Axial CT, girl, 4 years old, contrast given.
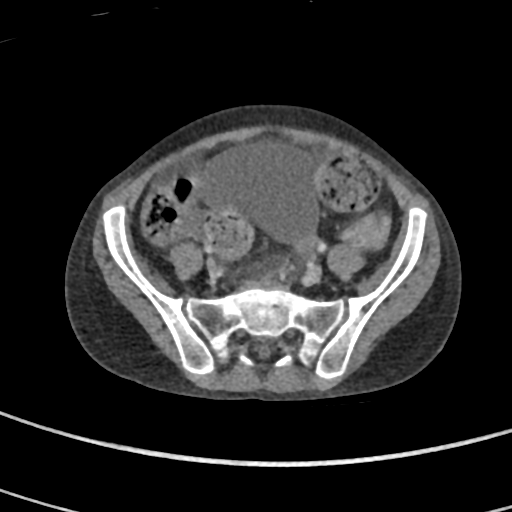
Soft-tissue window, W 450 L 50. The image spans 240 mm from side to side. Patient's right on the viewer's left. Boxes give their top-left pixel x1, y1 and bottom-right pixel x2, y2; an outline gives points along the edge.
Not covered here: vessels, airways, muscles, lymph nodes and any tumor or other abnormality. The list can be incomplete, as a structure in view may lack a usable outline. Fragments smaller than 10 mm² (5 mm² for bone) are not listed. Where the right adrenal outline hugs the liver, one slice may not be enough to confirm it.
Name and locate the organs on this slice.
- Large intestine: outline [195, 152, 200, 153, 204, 160, 200, 192, 203, 207, 213, 214, 230, 207, 253, 228, 253, 243, 240, 257, 219, 257, 192, 237, 156, 245, 142, 233, 140, 211, 150, 183, 163, 167]; outline [337, 152, 365, 160, 377, 174, 379, 196, 373, 205, 377, 209, 387, 208, 391, 213, 387, 241, 378, 251, 370, 252, 341, 241, 336, 233, 353, 215, 337, 213, 314, 189, 318, 165]
- Urinary bladder: outline [256, 139, 287, 142, 313, 161, 313, 174, 307, 185, 321, 203, 323, 220, 311, 235, 297, 244, 289, 245, 273, 239, 228, 203, 215, 212, 203, 202, 204, 169, 208, 159, 221, 150]
- Bones: outline [117, 206, 122, 206, 124, 209, 123, 223, 126, 241, 137, 268, 158, 292, 173, 299, 182, 300, 181, 312, 211, 356, 213, 366, 211, 371, 199, 374, 184, 367, 176, 342, 161, 314, 114, 259, 106, 239, 103, 215]; outline [252, 289, 288, 292, 315, 302, 342, 302, 341, 318, 320, 343, 315, 359, 309, 366, 300, 356, 306, 334, 298, 327, 287, 327, 276, 335, 250, 333, 237, 327, 226, 337, 227, 352, 219, 355, 189, 317, 186, 308, 190, 299, 215, 300]; x1=242 y1=358 x2=253 y2=365; x1=276 y1=355 x2=290 y2=366; outline [412, 208, 419, 208, 426, 214, 421, 247, 413, 267, 367, 319, 353, 345, 343, 372, 330, 378, 320, 376, 316, 369, 321, 354, 349, 317, 348, 300, 373, 292, 388, 275, 405, 240, 409, 211]
- Skin surface: outline [257, 103, 308, 106, 349, 122, 407, 168, 441, 208, 459, 254, 459, 306, 452, 330, 441, 350, 409, 379, 380, 391, 332, 399, 199, 401, 162, 393, 109, 371, 94, 360, 78, 340, 66, 308, 66, 263, 76, 230, 95, 195, 142, 153, 178, 128, 218, 110]